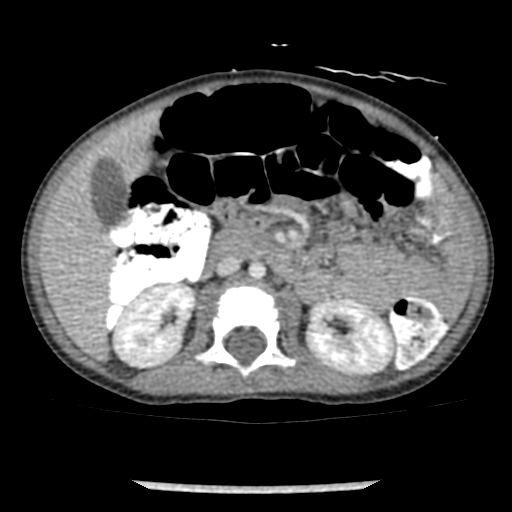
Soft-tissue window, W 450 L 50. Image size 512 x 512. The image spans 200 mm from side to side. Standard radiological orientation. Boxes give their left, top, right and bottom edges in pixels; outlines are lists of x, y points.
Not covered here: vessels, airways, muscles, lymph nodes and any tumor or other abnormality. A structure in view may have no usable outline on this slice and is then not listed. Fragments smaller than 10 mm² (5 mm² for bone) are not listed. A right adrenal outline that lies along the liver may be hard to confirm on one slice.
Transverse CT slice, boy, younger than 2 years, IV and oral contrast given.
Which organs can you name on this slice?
Liver, gallbladder, large bowel, right kidney, small bowel, duodenum, vertebral canal and left kidney.
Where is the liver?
Outline (158, 108) (159, 117) (148, 140) (151, 163) (145, 171) (129, 180) (119, 159) (110, 153) (96, 156) (87, 171) (89, 209) (94, 220) (106, 230) (113, 252) (104, 312) (108, 359) (101, 362) (70, 337) (47, 297) (39, 264) (44, 219) (56, 191) (88, 151) (122, 126).
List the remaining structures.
Gallbladder: left=89, top=156, right=126, bottom=227
Large bowel: outline (147, 174) (161, 177) (178, 197) (208, 212) (214, 229) (195, 281) (159, 281) (148, 285) (123, 306) (108, 328) (106, 317) (115, 259) (110, 232) (125, 219) (132, 183); outline (252, 81) (288, 82) (310, 91) (313, 101) (308, 135) (293, 145) (264, 154) (155, 153) (152, 140) (163, 110) (173, 99) (191, 91); outline (403, 294) (433, 300) (451, 314) (454, 320) (439, 342) (423, 359) (406, 369) (397, 369) (393, 365) (396, 340) (389, 320) (389, 313) (395, 300)
Right kidney: outline (167, 283) (186, 285) (194, 293) (194, 303) (181, 347) (173, 357) (159, 365) (130, 365) (120, 359) (113, 349) (114, 327) (125, 307) (135, 297) (150, 288)
Small bowel: outline (320, 98) (357, 106) (367, 116) (404, 135) (429, 158) (448, 184) (467, 217) (476, 254) (469, 293) (457, 315) (432, 297) (407, 291) (395, 295) (384, 312) (353, 297) (341, 295) (305, 303) (284, 280) (302, 254) (331, 268) (336, 262) (335, 243) (339, 238) (394, 245) (407, 254) (432, 260) (435, 250) (416, 242) (409, 211) (397, 212) (376, 225) (370, 225) (362, 219) (349, 217) (330, 200) (295, 206) (264, 204) (260, 210) (271, 215) (274, 221) (269, 228) (227, 226) (209, 209) (178, 194) (159, 166) (163, 158) (174, 154) (266, 156) (294, 147) (313, 134) (313, 110)
Duodenum: outline (226, 228) (254, 230) (268, 235) (290, 254) (292, 258) (290, 269) (284, 274) (279, 274) (263, 258) (227, 254) (217, 260) (212, 275) (207, 279) (203, 279) (202, 273) (210, 243) (218, 231)
Vertebral canal: left=229, top=334, right=261, bottom=361
Left kidney: outline (331, 299) (356, 302) (383, 319) (393, 338) (393, 353) (383, 368) (368, 374) (352, 375) (327, 367) (312, 354) (306, 343) (309, 312) (315, 304)
Bone: outline (240, 286) (257, 287) (273, 298) (273, 306) (277, 310) (276, 321) (279, 324) (275, 346) (282, 355) (295, 361) (293, 365) (264, 364) (244, 375) (231, 364) (216, 361) (205, 363) (197, 359) (197, 356) (209, 350) (214, 344) (215, 333) (212, 322) (218, 314) (220, 297) (227, 289) with a hole (236, 325) (255, 325) (267, 339) (266, 349) (248, 368) (239, 366) (223, 348) (221, 342) (221, 339)
Body surface (skin): outline (223, 74) (323, 78) (347, 85) (405, 114) (435, 138) (463, 171) (489, 223) (493, 243) (492, 286) (481, 320) (463, 350) (441, 374) (423, 387) (392, 400) (353, 406) (298, 401) (147, 405) (116, 395) (86, 380) (61, 361) (42, 337) (24, 292) (21, 243) (30, 205) (50, 167) (80, 135) (116, 110) (149, 94)